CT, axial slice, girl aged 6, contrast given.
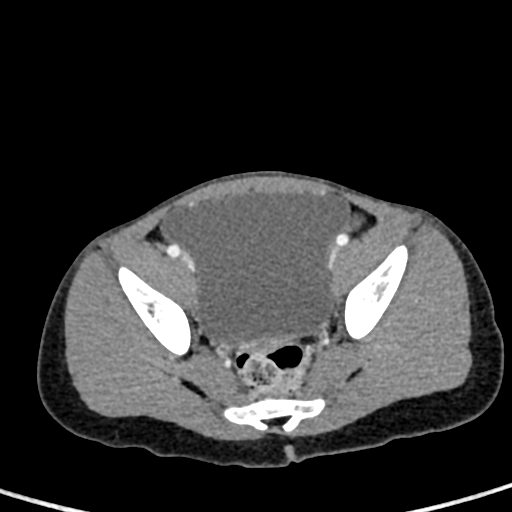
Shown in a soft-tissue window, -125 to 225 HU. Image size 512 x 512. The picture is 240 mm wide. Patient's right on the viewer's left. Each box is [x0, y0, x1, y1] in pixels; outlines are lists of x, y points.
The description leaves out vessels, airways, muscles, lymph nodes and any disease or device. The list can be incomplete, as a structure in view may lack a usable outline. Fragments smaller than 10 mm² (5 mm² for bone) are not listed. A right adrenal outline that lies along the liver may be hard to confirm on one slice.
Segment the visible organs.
[{"structure": "urinary bladder", "location": ["outline 260,188 337,194 347,200 350,218 345,230 331,246 327,259 330,300 322,319 313,329 294,335 223,343 211,335 202,321 194,257 185,247 163,237 161,221 168,211 188,202"]},
{"structure": "rectum", "location": ["outline 289,341 306,344 312,351 307,373 299,388 294,393 282,397 249,396 236,376 233,365 234,355 243,350 264,350"]},
{"structure": "large intestine", "location": ["[348, 211, 367, 232]"]},
{"structure": "skeleton", "location": ["outline 122,267 181,308 190,331 189,345 184,353 176,354 169,350 144,323 119,281 118,274", "outline 268,399 297,401 320,399 323,401 324,405 316,415 302,418 297,425 289,431 284,428 284,425 292,417 290,414 260,419 259,421 266,427 264,429 258,429 249,424 233,422 227,418 224,413 230,408 242,408", "outline 399,246 405,247 407,259 394,294 375,325 365,335 360,338 351,336 345,323 345,304 349,293"]},
{"structure": "outer skin contour", "location": ["outline 263,170 312,175 378,198 419,208 438,218 457,235 483,274 506,350 501,386 482,414 446,431 364,451 313,459 274,471 212,465 162,457 137,449 109,447 73,434 51,416 37,385 38,350 54,294 78,254 103,232 187,188 229,174"]}]